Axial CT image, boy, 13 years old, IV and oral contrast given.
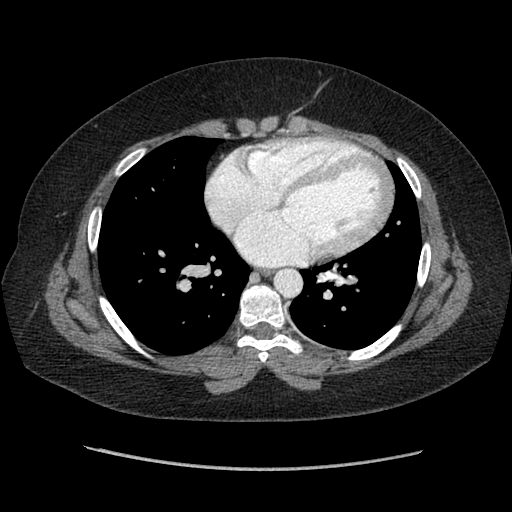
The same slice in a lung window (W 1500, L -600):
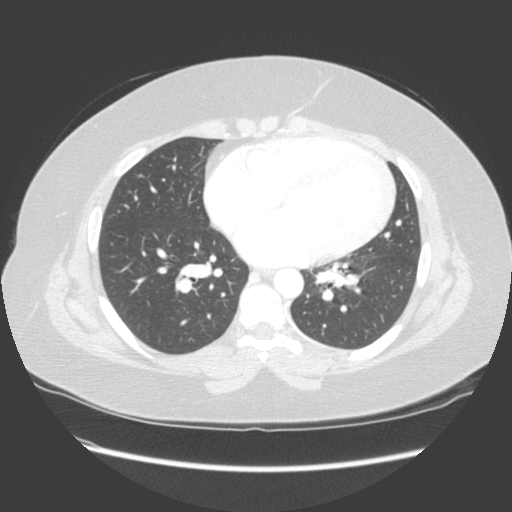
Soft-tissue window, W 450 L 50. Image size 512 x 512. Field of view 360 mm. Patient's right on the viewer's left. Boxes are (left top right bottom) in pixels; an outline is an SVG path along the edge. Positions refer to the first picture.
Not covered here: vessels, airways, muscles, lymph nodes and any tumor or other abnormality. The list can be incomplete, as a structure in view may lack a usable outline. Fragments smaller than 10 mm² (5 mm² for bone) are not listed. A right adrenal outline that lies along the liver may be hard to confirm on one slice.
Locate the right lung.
Outline M185 136L219 141L205 163L203 207L209 224L227 239L249 272L233 318L222 334L194 351L165 353L139 339L110 302L100 275L98 242L104 211L122 176L153 150Z with a hole M159 247L166 253L164 258L157 254Z with a hole M212 254L216 257L212 267H220L222 274L218 278L210 275L194 279L192 286L195 289L186 294L177 291L175 279L179 270L187 263H204Z with a hole M164 265L166 272L161 274L157 269Z.
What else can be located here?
Heart: outline M289 135L328 136L363 146L383 162L394 186L387 218L370 238L338 257L312 266L270 265L249 256L214 223L204 200L210 174L229 153L250 142Z
Spinal canal: outline M260 323H266L271 328V334L266 338H260L255 334V327Z
Esophagus: (257 268 274 276)
Left lung: outline M389 164H394L403 175L417 208L421 246L411 294L395 322L370 343L356 349L321 343L304 333L290 312L292 303L304 289L301 272L319 270L314 275L315 283L326 286L321 292L326 301L334 296V288L344 286L360 292L357 286L360 277L347 273L345 258L378 235L390 218L396 200V183Z
Bones: outline M97 206L99 207L101 212V217L97 242L94 249L92 250L88 242V222L90 215L94 208Z; outline M100 298H103L109 303L117 316L130 332L137 345L144 353L140 352L130 345L115 330L102 310L100 305Z; outline M139 149H142L144 151L143 154L120 175H115L114 171L119 164L127 156Z; outline M278 334H282L296 342L300 347V351L295 353L282 345H275L265 351L268 355L263 361L258 356V354L262 351L260 349L252 345L239 346L237 344L238 341L244 336H250L257 340H271Z; outline M253 286H265L278 295L281 311L283 314V321L279 327H276L269 322L262 320L250 326L244 325L241 321V300L243 294L247 289Z; outline M396 326L400 327L397 335L381 351L368 358L359 360L349 359L353 352L371 345Z; outline M398 158L403 160L413 170L416 175L421 190L419 197L415 194L402 171L398 163Z; outline M426 243L430 247V263L425 281L422 285H420L418 282V265L422 249L424 244Z
Skin surface: outline M266 56L314 60L362 74L426 109L475 158L497 196L511 242L510 294L488 358L455 383L415 401L362 415L307 421L221 423L153 419L97 405L34 373L24 362L14 338L1 294V274L16 246L22 206L40 169L79 127L139 88L193 66Z